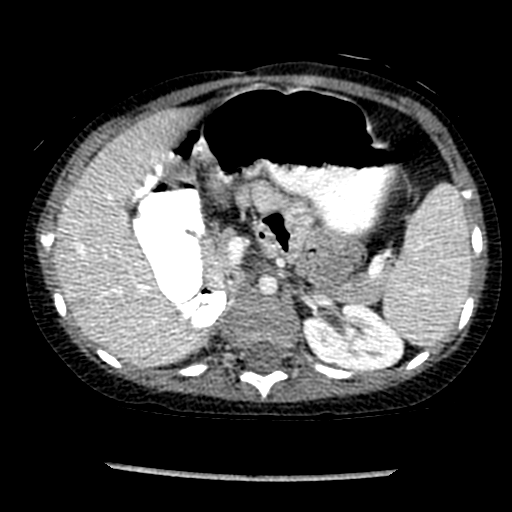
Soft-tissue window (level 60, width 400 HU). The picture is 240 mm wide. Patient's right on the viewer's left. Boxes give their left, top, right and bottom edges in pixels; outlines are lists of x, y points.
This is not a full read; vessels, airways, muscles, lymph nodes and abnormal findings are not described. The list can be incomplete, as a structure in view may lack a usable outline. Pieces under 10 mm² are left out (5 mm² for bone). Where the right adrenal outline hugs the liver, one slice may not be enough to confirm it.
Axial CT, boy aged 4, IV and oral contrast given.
Structures:
Spinal canal: left=245, top=346, right=280, bottom=372. Liver: outline (186, 106) (200, 107) (199, 117) (156, 158) (129, 193) (124, 209) (160, 293) (179, 309) (184, 321) (203, 330) (209, 337) (202, 346) (189, 353) (146, 368) (93, 341) (74, 317) (56, 272) (58, 218) (77, 177) (111, 140) (157, 112). Spleen at outline (439, 183) (452, 184) (461, 197) (469, 247) (469, 281) (455, 322) (438, 343) (425, 348) (408, 341) (386, 321) (382, 296) (414, 212) (426, 194). Stomach: outline (258, 85) (322, 90) (363, 107) (384, 143) (397, 154) (391, 193) (383, 214) (375, 224) (360, 231) (337, 231) (326, 223) (311, 199) (287, 193) (267, 175) (253, 175) (237, 183) (220, 211) (210, 212) (204, 207) (197, 171) (202, 117) (213, 103) (228, 93). Pancreas at left=218, top=226, right=236, bottom=258; outline (386, 264) (390, 265) (391, 269) (385, 280) (381, 293) (376, 300) (369, 303) (363, 303) (351, 301) (338, 301) (335, 298) (344, 289) (348, 281) (356, 274) (363, 272) (369, 278) (376, 278) (384, 269). Duodenum: outline (210, 216) (220, 216) (225, 221) (225, 226) (217, 235) (215, 245) (218, 258) (227, 265) (235, 275) (236, 286) (234, 289) (216, 289) (204, 283) (202, 249) (206, 232) (206, 218). The small intestine is at outline (197, 124) (200, 132) (196, 145) (196, 176) (199, 209) (204, 223) (204, 231) (197, 241) (200, 281) (206, 288) (228, 294) (224, 310) (208, 326) (198, 326) (185, 319) (182, 309) (163, 293) (134, 233) (126, 208) (130, 195) (154, 163); outline (258, 177) (266, 178) (292, 198) (309, 200) (319, 216) (320, 223) (311, 227) (299, 259) (293, 266) (289, 265) (284, 255) (272, 257) (265, 254) (258, 245) (254, 237) (254, 230) (260, 219) (257, 208) (248, 206) (245, 209) (245, 220) (241, 220) (240, 208) (233, 199) (233, 190) (239, 184). Large intestine: outline (319, 226) (324, 226) (334, 234) (353, 236) (359, 239) (364, 249) (362, 262) (351, 273) (342, 288) (332, 294) (315, 288) (296, 274) (302, 252) (312, 230). The left kidney is at outline (347, 304) (366, 307) (401, 338) (401, 354) (391, 365) (379, 369) (349, 369) (323, 361) (313, 351) (304, 333) (304, 321) (313, 317) (324, 317) (339, 322) (338, 313). Bones: left=41, top=233, right=54, bottom=249; left=54, top=293, right=65, bottom=315; left=97, top=349, right=120, bottom=367; left=180, top=364, right=206, bottom=375; outline (275, 371) (281, 371) (287, 376) (284, 379) (280, 379) (274, 382) (265, 396) (263, 396) (261, 392) (253, 384) (247, 381) (243, 381) (240, 378) (240, 376) (245, 372) (252, 372) (261, 376) (266, 376); left=315, top=364, right=352, bottom=378; left=407, top=352, right=428, bottom=369; left=459, top=298, right=473, bottom=328; left=462, top=191, right=470, bottom=197; left=471, top=227, right=482, bottom=253. The skin surface is at outline (294, 60) (344, 64) (382, 75) (426, 96) (455, 126) (485, 179) (499, 224) (501, 285) (495, 315) (483, 341) (460, 373) (433, 396) (409, 407) (363, 417) (324, 415) (285, 419) (263, 415) (200, 415) (126, 403) (99, 393) (82, 381) (54, 351) (41, 332) (28, 300) (24, 275) (24, 230) (42, 182) (63, 151) (90, 121) (144, 88) (192, 72) (243, 70).